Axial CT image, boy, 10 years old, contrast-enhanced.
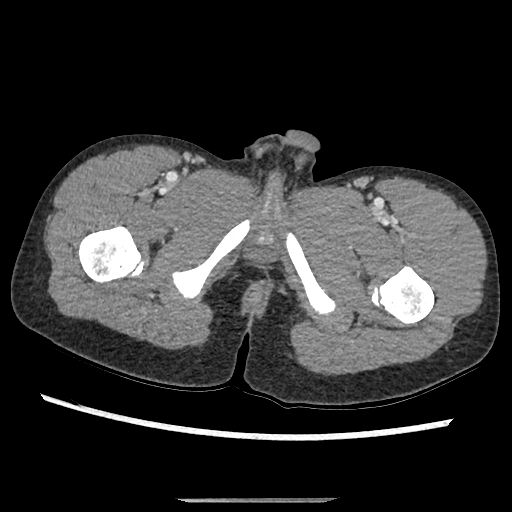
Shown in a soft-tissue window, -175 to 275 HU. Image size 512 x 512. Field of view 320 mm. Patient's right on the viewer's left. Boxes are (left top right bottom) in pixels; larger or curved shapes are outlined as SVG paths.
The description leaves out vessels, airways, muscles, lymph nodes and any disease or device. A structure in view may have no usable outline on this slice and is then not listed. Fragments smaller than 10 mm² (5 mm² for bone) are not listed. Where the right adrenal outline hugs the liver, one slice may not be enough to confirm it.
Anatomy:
| Structure | Location |
|---|---|
| Right proximal femur | outline M118 226H123L130 233L143 260L142 269L134 276L128 274L108 281H97L91 278L83 269L78 253L79 245L91 233Z |
| Left proximal femur | (371 266 434 323) |
| Other bones | outline M245 220H248L249 222V229L241 241L223 256L211 269L198 294L191 298L184 297L173 282L172 274L174 272L190 270L202 264L211 255L224 236L231 229Z; outline M289 233L294 236L301 247L304 257L318 285L333 301L335 306L331 311L327 313H320L310 304L301 278L288 253L286 240Z |
| Skin surface | outline M292 130L308 133L317 143L315 164L311 170L315 183L368 166L412 168L445 178L476 204L491 232L499 280L497 331L490 348L476 364L427 389L396 399L343 406L293 404L260 393L245 381L250 348L247 333L236 351L234 369L228 380L210 387H179L132 377L89 361L38 335L19 319L10 289L26 230L50 182L86 148L116 136L155 134L185 140L222 158H232L260 138Z |